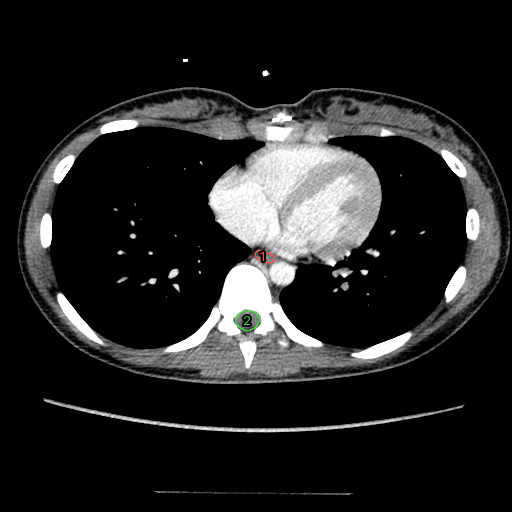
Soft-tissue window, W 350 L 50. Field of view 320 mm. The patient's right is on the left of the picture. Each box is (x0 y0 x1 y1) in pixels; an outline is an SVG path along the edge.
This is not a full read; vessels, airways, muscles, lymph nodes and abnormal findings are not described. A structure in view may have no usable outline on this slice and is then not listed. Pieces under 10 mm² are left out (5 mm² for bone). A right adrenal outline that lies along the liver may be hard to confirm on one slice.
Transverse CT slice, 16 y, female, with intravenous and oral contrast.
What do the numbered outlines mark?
1: esophagus
2: vertebral canal
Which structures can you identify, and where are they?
Vertebral canal: (235 310 259 330)
Right lung: outline M138 128H168L214 140H248L260 144L221 173L207 192V206L213 220L249 249L247 256L227 270L209 314L195 330L178 341L154 347L125 345L96 330L62 290L52 258V213L62 181L78 157L101 136Z with a hole M131 231L138 235L134 240L127 236Z with a hole M120 248L128 254L118 256L115 252Z with a hole M173 267H178L180 273L173 280H168L165 276Z with a hole M123 275L131 277L120 284L113 283Z with a hole M152 275L158 279L153 286H138Z with a hole M172 281L180 285V294L169 285Z
Left lung: outline M347 136L406 138L428 148L457 177L465 202V244L459 263L439 300L412 327L369 345H341L309 335L292 322L280 301L282 291L296 279L300 267H329L331 276L341 281L331 292H346L350 288L349 280L354 277V270L346 263L352 253L365 244L376 225L384 198L382 182L365 156L336 142Z with a hole M366 245L377 247L380 256H366L363 253Z with a hole M361 267L370 271L366 276L357 273Z
Heart: outline M292 142L326 144L352 152L364 159L378 178L380 204L373 225L352 251L337 259L308 260L249 245L230 233L216 219L210 207V190L230 168L262 148Z
Esophagus: (255 250 274 263)
Right breast: outline M178 88H202L227 94L239 101L242 110L232 117L199 121L132 117L96 124L92 122L100 112L128 100Z
Left breast: outline M330 88L376 91L426 104L452 119L471 136L478 149V157L475 161H469L450 145L422 133L375 123L331 121L311 114L306 108L307 96Z
Bone: (40 214 51 247); outline M69 155L73 156L74 158L71 166L59 182L54 181L53 173L56 166L61 160Z; outline M59 294H61L67 300L78 315L101 341V343L90 339L69 320L63 312L58 301Z; (101 120 136 133); outline M239 265L257 268L266 279L270 301L279 305L298 330L321 344L306 346L294 341L272 312L269 316L273 328L264 334H258L255 329L261 323L260 315L252 309H243L233 317V322L240 331L238 334H228L218 328L224 318L221 313L200 343L179 351H166L170 346L191 336L204 324L212 310L220 303L228 274Z; (240 341 255 367); (267 127 291 140); outline M406 333L410 334L407 340L399 347L390 352L374 358H359L352 355L354 353L361 352L372 346Z; (381 130 389 135); outline M443 150H446L451 153L462 163L466 170V174L464 176H459L451 169L442 155Z; outline M461 267L465 269L464 282L456 294L449 301H447L445 295L446 288L456 271Z; (466 209 479 239)
Body surface (skin): outline M178 87L214 89L254 106L293 102L326 88H357L409 98L444 113L464 128L487 156L510 213V261L497 285L475 313L436 348L400 367L368 375L292 383L209 385L136 375L85 354L51 325L24 283L17 252L18 221L24 197L47 156L85 120L124 100Z